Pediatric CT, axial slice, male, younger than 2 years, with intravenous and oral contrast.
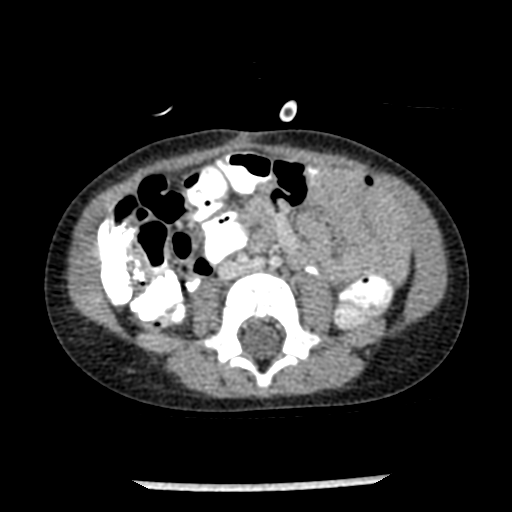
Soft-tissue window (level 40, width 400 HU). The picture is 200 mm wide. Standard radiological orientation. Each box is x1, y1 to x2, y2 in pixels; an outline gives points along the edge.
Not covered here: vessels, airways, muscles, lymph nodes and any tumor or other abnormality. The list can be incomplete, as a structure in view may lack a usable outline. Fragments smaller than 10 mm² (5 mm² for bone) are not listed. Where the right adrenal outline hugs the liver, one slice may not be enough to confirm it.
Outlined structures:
- Small intestine: outline [152, 171, 169, 172, 178, 179, 191, 206, 192, 218, 203, 232, 203, 255, 215, 267, 211, 276, 186, 278, 169, 266, 153, 271, 147, 268, 135, 241, 135, 212, 140, 201, 134, 187, 141, 177]; x1=140 y1=318 x2=170 y2=331; outline [277, 155, 326, 166, 364, 170, 392, 188, 405, 206, 410, 229, 409, 270, 400, 287, 395, 289, 390, 280, 379, 272, 365, 270, 337, 290, 315, 265, 290, 265, 276, 241, 261, 253, 249, 253, 252, 232, 240, 221, 236, 204, 252, 195, 258, 184, 271, 180, 273, 158]; 33.7 cm²
- Large intestine: outline [126, 191, 132, 192, 138, 201, 134, 210, 133, 237, 146, 269, 152, 273, 168, 267, 177, 277, 186, 309, 180, 323, 170, 323, 164, 317, 144, 321, 128, 308, 112, 304, 104, 289, 100, 276, 102, 251, 97, 230, 104, 216]; outline [234, 151, 254, 151, 270, 157, 271, 176, 269, 181, 258, 183, 251, 194, 234, 205, 240, 223, 249, 229, 248, 243, 213, 264, 204, 254, 204, 231, 194, 219, 192, 205, 182, 188, 180, 177, 186, 170]; x1=334 y1=272 x2=392 y2=331; 22.3 cm²
- Bones: outline [254, 273, 269, 274, 285, 282, 293, 296, 300, 327, 319, 339, 309, 348, 304, 359, 298, 357, 295, 364, 280, 368, 271, 376, 266, 386, 259, 385, 255, 374, 249, 369, 231, 366, 229, 359, 221, 362, 218, 351, 205, 344, 222, 327, 230, 288, 241, 278] with a hole [266, 314, 277, 318, 285, 328, 283, 351, 286, 356, 275, 362, 265, 374, 259, 374, 248, 360, 239, 356, 241, 348, 236, 332, 240, 324, 251, 315]
- Skin surface: outline [211, 129, 302, 129, 342, 136, 397, 162, 437, 196, 463, 242, 469, 293, 463, 323, 453, 346, 427, 376, 398, 393, 363, 403, 247, 411, 191, 411, 161, 407, 122, 395, 92, 378, 70, 358, 52, 327, 44, 293, 50, 243, 65, 210, 93, 179, 135, 150, 164, 138]